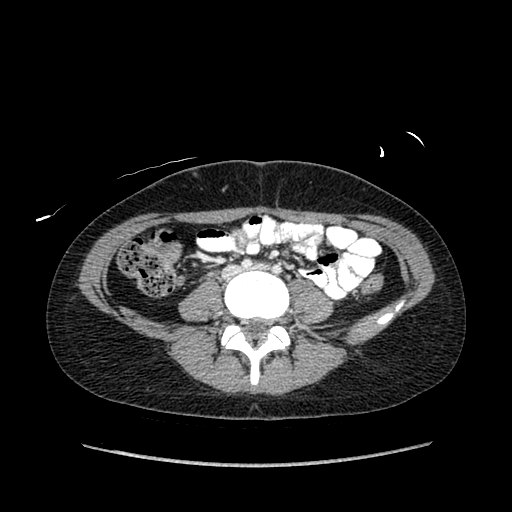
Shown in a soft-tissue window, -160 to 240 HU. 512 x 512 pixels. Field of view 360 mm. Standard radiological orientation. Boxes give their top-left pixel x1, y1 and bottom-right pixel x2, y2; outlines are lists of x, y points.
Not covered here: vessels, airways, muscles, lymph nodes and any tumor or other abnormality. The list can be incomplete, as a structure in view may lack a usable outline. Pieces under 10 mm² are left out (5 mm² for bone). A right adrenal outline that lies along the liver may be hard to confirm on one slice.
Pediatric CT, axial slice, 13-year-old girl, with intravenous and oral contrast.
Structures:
[{"structure": "large bowel", "location": ["outline [158, 227, 169, 228, 180, 235, 183, 249, 173, 268, 178, 275, 185, 276, 185, 281, 171, 294, 153, 298, 141, 292, 136, 282, 119, 270, 116, 257, 125, 241, 144, 235]", "outline [376, 272, 380, 272, 383, 277, 382, 286, 380, 290, 373, 295, 363, 295, 361, 293, 361, 288, 364, 282, 372, 274]"]},
{"structure": "small bowel", "location": ["outline [256, 213, 267, 214, 278, 222, 347, 228, 359, 238, 375, 240, 382, 251, 375, 258, 372, 270, 358, 285, 344, 297, 332, 299, 298, 271, 316, 268, 317, 265, 291, 250, 287, 244, 273, 243, 251, 255, 234, 251, 208, 252, 195, 242, 199, 229, 235, 228]"]},
{"structure": "bone", "location": ["outline [229, 325, 235, 325, 239, 327, 240, 331, 244, 335, 245, 340, 250, 347, 255, 350, 257, 350, 266, 341, 270, 329, 274, 326, 282, 327, 289, 337, 289, 343, 283, 349, 271, 350, 259, 359, 259, 377, 256, 384, 253, 384, 250, 381, 251, 361, 249, 357, 238, 349, 226, 348, 222, 344, 221, 338, 224, 330]", "outline [249, 272, 269, 274, 284, 284, 288, 291, 289, 302, 286, 310, 281, 315, 275, 318, 262, 318, 259, 316, 241, 318, 229, 310, 224, 300, 229, 282, 233, 278]", "x1=377 y1=313 x2=392 y2=324"]},
{"structure": "body surface (skin)", "location": ["outline [227, 160, 297, 160, 338, 168, 392, 194, 428, 221, 455, 263, 465, 300, 463, 344, 455, 364, 440, 382, 408, 401, 379, 411, 267, 421, 190, 417, 123, 405, 89, 392, 62, 370, 48, 340, 46, 308, 54, 274, 73, 240, 103, 212, 156, 180, 190, 166]"]}]